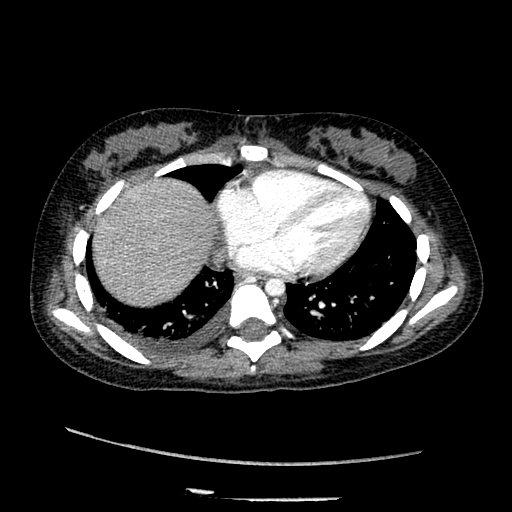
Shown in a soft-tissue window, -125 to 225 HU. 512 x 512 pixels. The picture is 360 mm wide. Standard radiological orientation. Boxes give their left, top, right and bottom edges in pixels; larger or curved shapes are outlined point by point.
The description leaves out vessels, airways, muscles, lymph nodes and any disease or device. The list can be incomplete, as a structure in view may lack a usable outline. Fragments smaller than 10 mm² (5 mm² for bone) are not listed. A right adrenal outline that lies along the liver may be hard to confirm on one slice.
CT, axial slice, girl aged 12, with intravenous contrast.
Structures:
Right breast: outline (168, 107) (229, 112) (240, 118) (241, 128) (235, 142) (228, 147) (193, 151) (118, 173) (80, 213) (70, 213) (56, 202) (52, 195) (54, 182) (85, 139) (128, 114)
Right lung: outline (88, 257) (106, 292) (118, 302) (133, 308) (149, 309) (173, 301) (204, 268) (215, 272) (228, 270) (233, 284) (227, 300) (212, 314) (198, 315) (185, 312) (187, 328) (182, 335) (147, 335) (140, 329) (130, 331) (109, 316) (90, 284) (86, 265); outline (202, 164) (218, 164) (223, 166) (236, 167) (239, 171) (236, 175) (229, 179) (212, 198) (208, 198) (204, 196) (194, 185) (185, 180) (175, 177) (172, 174) (174, 171) (181, 168)
Liver: outline (156, 177) (187, 182) (203, 196) (212, 212) (214, 239) (202, 266) (177, 293) (155, 305) (130, 307) (113, 296) (98, 277) (92, 238) (100, 218) (123, 192)
Heart: outline (262, 166) (313, 172) (368, 197) (371, 217) (363, 238) (353, 253) (328, 276) (314, 281) (287, 280) (235, 268) (229, 263) (217, 214) (219, 193) (226, 183) (243, 171)
Spinal canal: left=240, top=317, right=266, bottom=341
Esophagus: left=244, top=273, right=257, bottom=283
Left breast: outline (312, 112) (358, 114) (383, 122) (408, 136) (424, 150) (443, 176) (447, 185) (443, 202) (434, 207) (418, 205) (391, 185) (332, 167) (291, 150) (281, 135) (284, 122) (296, 114)
Left lung: outline (379, 199) (389, 203) (415, 238) (415, 267) (405, 296) (390, 316) (361, 337) (329, 339) (305, 334) (284, 315) (287, 284) (319, 282) (346, 262) (366, 236)
Bones: outline (59, 309) (65, 309) (73, 313) (88, 328) (88, 331) (86, 332) (80, 330) (72, 325) (67, 324) (57, 317) (54, 314) (54, 311); left=72, top=230, right=88, bottom=263; left=75, top=275, right=92, bottom=309; outline (120, 181) (123, 183) (123, 185) (119, 193) (105, 209) (97, 213) (96, 207) (102, 196) (112, 186); outline (99, 325) (112, 331) (126, 343) (128, 343) (148, 361) (147, 363) (140, 363) (134, 361) (113, 348) (100, 334) (97, 328); outline (180, 158) (183, 160) (185, 164) (183, 166) (177, 167) (160, 175) (156, 175) (156, 173) (160, 169); outline (273, 331) (277, 332) (280, 337) (280, 341) (268, 348) (255, 361) (253, 361) (245, 352) (237, 348) (234, 348) (228, 345) (227, 343) (227, 341) (234, 336) (241, 338) (245, 342) (261, 341); left=230, top=285, right=275, bottom=326; left=241, top=146, right=266, bottom=160; outline (321, 164) (352, 179) (361, 187) (361, 189) (354, 189) (334, 177) (320, 172) (318, 170) (318, 167); outline (401, 312) (404, 312) (405, 315) (398, 327) (389, 336) (373, 347) (363, 350) (361, 349) (361, 347) (385, 323) (390, 321); outline (392, 196) (400, 200) (409, 211) (411, 219) (408, 222) (401, 217) (391, 204) (390, 198); outline (420, 268) (423, 268) (425, 270) (425, 278) (418, 294) (415, 298) (413, 298) (410, 291) (414, 275); outline (450, 289) (452, 289) (454, 293) (449, 298) (445, 299) (443, 303) (432, 308) (416, 320) (412, 320) (420, 311) (436, 298) (438, 294); left=416, top=235, right=430, bottom=262
Skin surface: outline (154, 108) (198, 108) (233, 114) (358, 113) (404, 133) (427, 153) (441, 171) (473, 238) (481, 265) (483, 292) (472, 322) (454, 342) (431, 357) (366, 379) (316, 389) (250, 393) (136, 390) (102, 383) (67, 365) (44, 343) (30, 310) (32, 252) (40, 214) (58, 174) (88, 137) (123, 116)